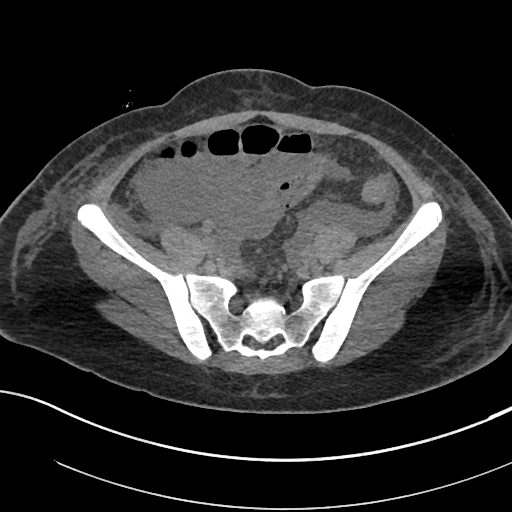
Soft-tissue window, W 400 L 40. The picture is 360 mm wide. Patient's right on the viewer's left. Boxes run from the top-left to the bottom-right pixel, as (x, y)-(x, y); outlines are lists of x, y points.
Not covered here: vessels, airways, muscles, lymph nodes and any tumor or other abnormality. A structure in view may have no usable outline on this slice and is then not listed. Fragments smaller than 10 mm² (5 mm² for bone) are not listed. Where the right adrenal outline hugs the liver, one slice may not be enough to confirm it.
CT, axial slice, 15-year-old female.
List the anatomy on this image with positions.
[{"structure": "small intestine", "location": ["outline (252, 123) (311, 134) (321, 147) (325, 165) (309, 193) (289, 208) (264, 237) (232, 238) (219, 244) (226, 272) (203, 275) (197, 270) (205, 253) (194, 226) (214, 215) (204, 174) (203, 145) (206, 136) (215, 130)"], "area": "about 59.4 cm² on this slice"},
{"structure": "large intestine", "location": ["(158, 139)-(200, 173)", "(361, 177)-(387, 205)"], "area": "about 8.8 cm² on this slice"},
{"structure": "skeleton", "location": ["outline (89, 204) (97, 206) (122, 239) (146, 261) (170, 275) (182, 275) (187, 288) (187, 300) (203, 330) (210, 352) (208, 356) (201, 359) (192, 353) (186, 345) (178, 330) (161, 282) (150, 272) (104, 243) (78, 219) (79, 209)", "outline (431, 202) (436, 203) (441, 211) (438, 224) (369, 282) (343, 341) (334, 355) (325, 361) (315, 357) (313, 348) (337, 301) (313, 326) (301, 345) (293, 345) (282, 353) (264, 358) (244, 355) (236, 349) (226, 350) (209, 320) (192, 304) (186, 278) (188, 274) (220, 277) (235, 287) (227, 303) (233, 316) (240, 316) (255, 302) (270, 300) (287, 316) (302, 305) (302, 288) (313, 279) (341, 276) (343, 291) (348, 279) (356, 278) (376, 263) (393, 246) (418, 210) with a hole (278, 333) (285, 340) (272, 350) (254, 350) (242, 343) (245, 335) (265, 342)"]},
{"structure": "outer skin contour", "location": ["outline (236, 68) (271, 70) (314, 86) (347, 86) (378, 96) (442, 140) (477, 175) (511, 217) (509, 349) (480, 369) (446, 385) (362, 409) (333, 413) (236, 413) (183, 405) (127, 389) (0, 336) (1, 212) (63, 148) (79, 136) (132, 108) (161, 104) (203, 76)"]}]